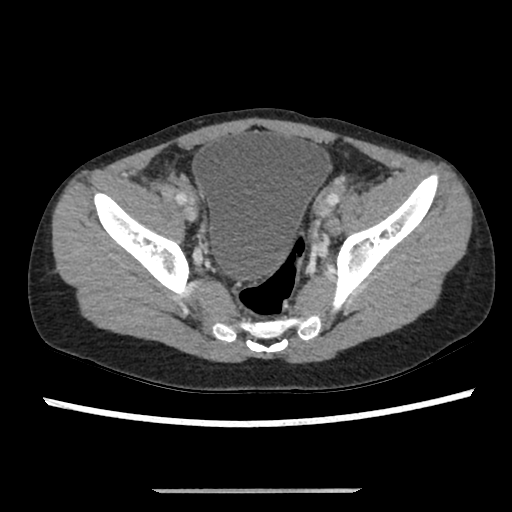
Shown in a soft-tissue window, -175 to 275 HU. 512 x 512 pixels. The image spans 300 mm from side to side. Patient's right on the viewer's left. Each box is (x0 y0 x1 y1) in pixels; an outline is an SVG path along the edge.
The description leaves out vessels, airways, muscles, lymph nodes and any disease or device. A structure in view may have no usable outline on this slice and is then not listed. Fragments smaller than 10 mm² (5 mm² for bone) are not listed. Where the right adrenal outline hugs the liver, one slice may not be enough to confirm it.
CT, axial slice, boy, 9 years old, IV contrast given.
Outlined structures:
The large intestine is at outline M300 230L305 236L307 248L301 262L297 285L287 309L271 317H258L242 310L236 303L235 290L241 285L260 280L274 271L289 251Z. Urinary bladder: outline M246 131L286 134L317 144L328 153L330 167L311 196L293 239L277 265L255 279L238 280L227 276L214 257L208 200L196 179L192 160L196 152L211 141Z. Skeleton: outline M97 193L105 194L139 224L179 246L188 265L185 284L187 292L181 295L166 287L106 231L94 202Z; outline M216 324H222L231 329L235 334V338L229 342L218 338L214 333L213 329V327Z; outline M312 316H316L319 319L320 326L317 334L307 340L300 337L298 333L300 325L298 323L292 324L286 327L277 335H272L269 337L255 335L241 326L243 323L253 325L259 322L264 323L284 321L290 319H295L300 322H304Z; outline M284 339L287 340V345L283 349L278 351L257 352L250 349L246 344V342L250 340L252 342H255L268 348L271 345L278 343Z; outline M431 175L437 177V185L421 221L389 250L340 306L335 308L333 302L338 278L337 257L343 243L352 234L366 230L391 215L419 184Z. Outer skin contour: outline M250 108H278L342 120L408 142L449 162L476 196L493 244L494 293L489 311L480 325L465 338L407 373L363 387L317 393L180 391L119 375L50 347L38 333L32 319L28 269L40 220L59 186L80 166L109 150L190 118Z.